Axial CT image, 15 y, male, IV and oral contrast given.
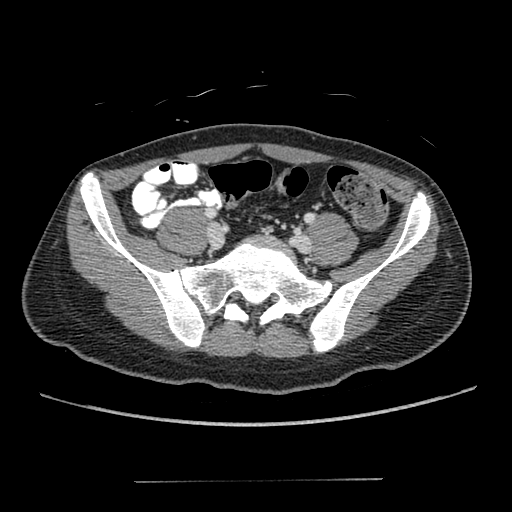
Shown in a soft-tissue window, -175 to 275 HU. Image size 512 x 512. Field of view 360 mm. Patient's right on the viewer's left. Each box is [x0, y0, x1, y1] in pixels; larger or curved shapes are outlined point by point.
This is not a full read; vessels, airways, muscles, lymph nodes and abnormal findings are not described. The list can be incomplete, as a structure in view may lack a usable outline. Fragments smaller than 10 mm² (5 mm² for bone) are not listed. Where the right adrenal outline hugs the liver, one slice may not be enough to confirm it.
Structures:
- Small intestine: outline 169,160 184,160 193,162 198,166 197,180 194,183 176,185 172,179 169,179 158,188 161,195 167,198 169,204 179,198 195,196 196,190 213,189 218,194 222,207 217,210 205,206 173,206 166,211 156,227 145,228 140,224 140,215 132,205 132,191 143,179 144,172
- Large intestine: outline 258,158 267,160 272,166 273,176 270,186 265,191 251,193 236,205 228,207 210,179 206,168 217,163 237,162; outline 294,166 305,167 309,177 309,185 306,191 301,196 296,198 289,198 277,192 275,188 275,182 282,171; outline 334,164 346,164 358,168 373,176 385,188 389,197 390,212 387,222 381,229 370,231 359,227 334,200 324,179 326,169
- Skeleton: outline 90,172 99,183 115,235 141,264 156,271 179,271 213,263 248,243 281,251 309,280 321,285 328,281 331,284 328,295 298,314 287,312 261,324 260,316 279,299 275,292 256,303 239,290 234,290 219,309 208,313 198,296 185,288 204,324 199,345 186,345 169,327 162,304 147,277 107,242 91,220 80,192 82,179; outline 229,304 236,304 248,316 247,319 242,321 232,320 224,317 225,308; outline 419,192 426,197 425,202 430,209 429,224 425,233 406,252 389,262 370,279 350,308 344,323 343,335 334,346 324,351 318,351 313,342 315,338 310,330 314,318 338,289 374,270 389,257 399,241 410,206
- Outer skin contour: outline 220,124 280,124 305,128 372,146 424,172 445,196 469,254 469,304 454,332 438,347 402,367 362,371 331,387 283,395 247,393 203,383 170,385 131,377 90,363 40,338 24,315 22,284 36,246 74,177 102,158 184,130